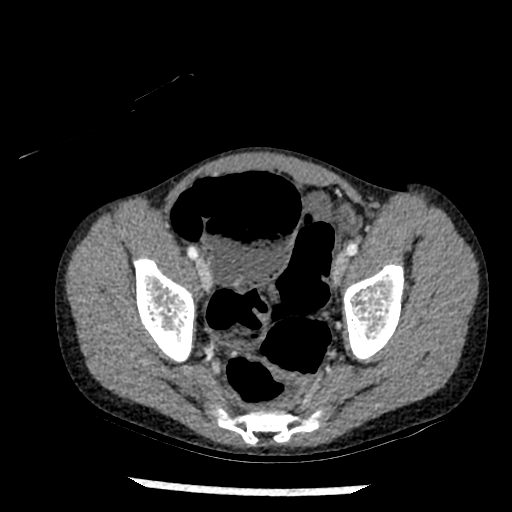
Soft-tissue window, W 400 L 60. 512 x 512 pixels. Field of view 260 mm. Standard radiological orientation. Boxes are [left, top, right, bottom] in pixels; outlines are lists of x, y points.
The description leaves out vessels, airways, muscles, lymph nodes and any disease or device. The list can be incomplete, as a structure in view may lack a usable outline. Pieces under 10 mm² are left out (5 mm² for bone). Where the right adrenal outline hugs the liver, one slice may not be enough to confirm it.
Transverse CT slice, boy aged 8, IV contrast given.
On this slice:
The small bowel is at [335, 203, 362, 234]. Large bowel: outline 245,169 270,170 291,180 313,216 311,221 327,220 334,226 335,251 332,298 326,308 314,315 279,317 267,327 254,347 240,349 221,345 209,335 204,305 214,289 225,286 211,276 201,249 175,234 168,221 168,212 178,193 198,178 with a hole 280,271 281,274 267,287 267,295 254,287 270,281. The bladder is at [305, 191, 331, 218]. Rectum: outline 294,317 323,319 333,333 331,345 314,379 300,399 285,409 251,410 242,407 225,382 223,367 226,360 233,355 253,356 274,323. Bone: outline 144,258 152,260 164,276 191,295 194,306 192,341 190,351 184,360 178,361 167,355 141,321 136,299 134,262; outline 219,409 223,410 231,420 252,413 288,414 297,418 286,424 289,431 295,427 301,426 305,420 308,420 317,411 320,413 315,418 318,426 311,431 294,432 286,441 278,442 274,437 280,433 279,431 253,430 252,434 257,441 254,444 250,444 246,442 239,433 221,427 218,424 218,419 220,417 218,414; outline 390,264 400,266 403,272 397,325 380,349 369,357 359,358 352,351 349,343 344,295 350,286 374,276 384,266. Body surface (skin): outline 246,147 272,147 305,154 380,186 426,185 445,195 462,213 479,242 486,265 488,326 477,377 465,397 452,410 432,421 349,449 299,457 253,457 203,449 132,425 100,410 80,392 64,363 55,319 56,274 72,232 85,216 106,202 150,188 214,155.